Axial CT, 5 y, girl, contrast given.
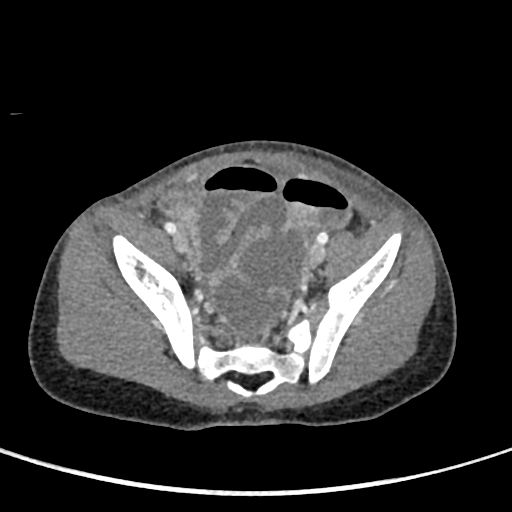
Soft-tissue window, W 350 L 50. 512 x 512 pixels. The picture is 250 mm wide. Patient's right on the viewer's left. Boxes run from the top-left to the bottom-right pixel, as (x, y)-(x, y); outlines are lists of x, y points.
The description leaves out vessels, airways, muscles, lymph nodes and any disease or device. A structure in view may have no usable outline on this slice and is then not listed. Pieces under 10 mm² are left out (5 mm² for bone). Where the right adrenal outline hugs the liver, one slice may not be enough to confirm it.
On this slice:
- Small intestine: (157, 187)-(194, 217)
- Large intestine: outline (227, 165) (253, 165) (265, 168) (278, 178) (301, 177) (322, 182) (343, 193) (352, 207) (351, 218) (345, 227) (326, 229) (320, 225) (314, 206) (298, 201) (285, 204) (288, 215) (281, 226) (284, 233) (304, 225) (315, 226) (318, 232) (303, 258) (291, 299) (279, 314) (277, 324) (257, 337) (238, 335) (232, 323) (213, 305) (210, 291) (229, 276) (249, 286) (253, 284) (253, 278) (241, 271) (238, 263) (254, 242) (271, 237) (271, 226) (265, 222) (251, 224) (223, 267) (212, 272) (199, 269) (202, 242) (198, 200) (206, 178)
- Bones: outline (396, 234) (399, 246) (391, 267) (344, 332) (327, 372) (315, 381) (310, 379) (308, 348) (301, 353) (303, 365) (294, 381) (283, 381) (264, 393) (258, 391) (274, 378) (271, 370) (228, 369) (210, 378) (197, 363) (190, 367) (185, 365) (174, 351) (161, 322) (124, 278) (114, 252) (114, 239) (121, 236) (175, 279) (191, 317) (193, 356) (196, 360) (203, 348) (230, 352) (255, 347) (281, 355) (294, 351) (289, 333) (301, 322) (308, 323) (310, 338) (314, 340) (329, 309) (330, 289) (360, 268); (229, 383)-(247, 395)
- Skin surface: outline (248, 140) (289, 141) (330, 152) (381, 181) (422, 215) (443, 255) (455, 301) (455, 348) (443, 376) (425, 392) (384, 415) (330, 427) (289, 425) (180, 430) (87, 413) (51, 397) (32, 372) (28, 332) (44, 268) (63, 232) (98, 200) (184, 156)